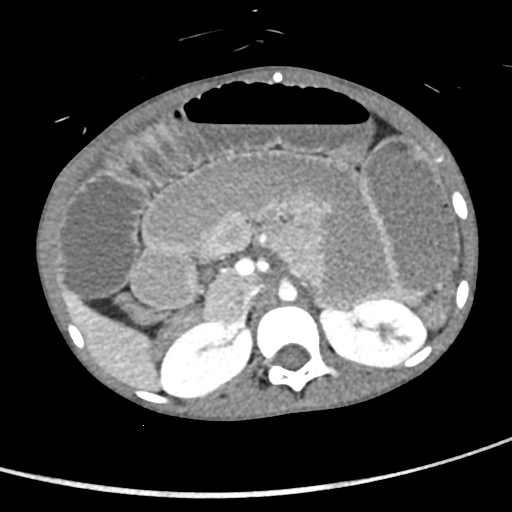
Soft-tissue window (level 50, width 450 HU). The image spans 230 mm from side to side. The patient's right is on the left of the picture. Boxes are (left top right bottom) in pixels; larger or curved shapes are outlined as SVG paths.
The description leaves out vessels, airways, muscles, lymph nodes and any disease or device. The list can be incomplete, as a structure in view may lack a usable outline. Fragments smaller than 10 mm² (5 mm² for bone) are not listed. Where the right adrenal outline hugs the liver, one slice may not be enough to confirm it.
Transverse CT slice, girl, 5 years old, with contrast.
Outlined structures:
- Vertebral canal: outline M289 344L301 346L307 353L306 360L297 367L284 366L277 359L278 351Z
- Liver: outline M63 291L97 314L137 330L147 338L149 355L160 384L158 390L143 389L120 381L99 365L86 339L68 313L62 297Z; area 8.6 cm²
- Pancreas: outline M228 269H232L236 273L243 276L254 274L259 276L261 280L257 285L242 295H237L231 286L225 280L219 277V275L223 271Z; (267 242 297 267); (318 300 348 308); (366 290 423 305); area 3.2 cm²
- Duodenum: outline M217 280H222L228 285L237 302L239 313L232 322L207 320L204 317L203 308L206 293L209 287Z; area 2.4 cm²
- Small bowel: outline M237 78L322 85L341 90L359 100L374 118L375 129L365 140L340 147L328 155L338 162L361 165L388 136H404L415 141L431 158L457 222L459 256L447 280L424 293L389 287L355 302L327 300L303 275L296 253L279 235L280 228L291 219L286 212L252 217L249 220L252 238L246 247L200 262L196 268L197 295L192 302L181 307L167 310L149 307L129 284L98 297L65 290L58 281L56 269L58 224L71 196L98 170L107 149L197 92Z; area 128.6 cm²
- Large bowel: outline M121 292H126L145 307L157 312H171L193 305H199L201 309V320L179 334L167 347L159 361L155 362L152 356V345L161 329L162 323L160 321L145 325L137 321L115 302V296Z; outline M366 141L368 143L367 149L363 159L359 163L343 161L331 155L332 153L338 150L356 146Z; outline M451 277L454 279L451 309L442 326L436 331H434L422 320L418 315L417 310L424 303L437 295L445 287Z; area 7.4 cm²
- Right kidney: outline M207 322L223 325L225 331L219 341L221 347L228 346L242 330H249L251 347L245 365L234 376L203 395L181 397L167 392L160 377L164 356L183 334Z; area 9.7 cm²
- Left kidney: outline M382 299L402 304L421 321L425 328L423 344L403 361L388 367L365 365L338 353L324 332L319 319L320 313L324 310L347 312L358 304Z; area 10.7 cm²
- Bone: (68 325 84 347); (136 391 166 403); outline M285 306L301 308L310 315L316 325L321 360L335 372L334 374L327 372L313 377L299 390L283 383L273 384L269 379V371L272 366L276 365L287 370L297 371L311 359L307 349L298 343L290 342L284 344L270 358H267L260 350L257 340L258 326L263 316L270 310Z; (404 346 431 366); (452 192 467 218); (456 281 468 307)
- Body surface (skin): outline M268 67L300 68L381 94L414 114L443 141L463 175L477 224L478 269L469 313L449 347L426 370L403 385L360 403L241 421L193 420L151 411L100 382L78 360L62 336L44 296L36 259V238L44 203L57 176L76 153L131 108L178 86L229 78Z